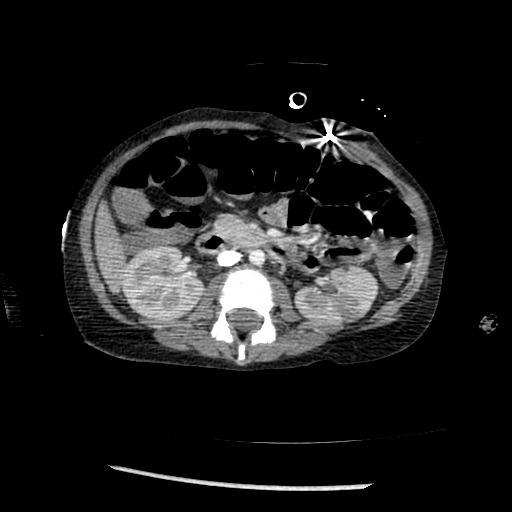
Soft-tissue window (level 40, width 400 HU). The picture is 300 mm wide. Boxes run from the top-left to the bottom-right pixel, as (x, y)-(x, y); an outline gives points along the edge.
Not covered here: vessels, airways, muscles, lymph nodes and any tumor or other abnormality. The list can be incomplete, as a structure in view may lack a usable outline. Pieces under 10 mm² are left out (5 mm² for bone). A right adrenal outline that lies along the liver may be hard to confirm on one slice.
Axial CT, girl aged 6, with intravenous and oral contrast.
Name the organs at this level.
Liver, gallbladder, large intestine, right kidney, duodenum, pancreas, small intestine and left kidney.
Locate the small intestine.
Outline (387, 191) (402, 197) (413, 212) (417, 226) (413, 237) (374, 249) (363, 262) (340, 263) (312, 271) (290, 263) (294, 244) (308, 252) (319, 253) (323, 246) (335, 244) (340, 238) (318, 228) (292, 230) (279, 227) (264, 221) (257, 212) (260, 207) (272, 204) (280, 197) (294, 194) (304, 194) (324, 206) (345, 207).
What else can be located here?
Liver: outline (101, 198) (103, 198) (107, 207) (124, 258) (124, 263) (119, 275) (117, 293) (112, 290) (106, 282) (94, 244) (96, 213)
Gallbladder: outline (115, 186) (131, 188) (144, 194) (151, 206) (151, 212) (140, 223) (127, 224) (120, 220) (115, 211) (112, 201) (112, 190)
Large intestine: outline (199, 127) (208, 127) (217, 134) (235, 131) (252, 138) (272, 136) (283, 142) (328, 150) (344, 159) (379, 169) (389, 179) (388, 185) (359, 201) (339, 205) (323, 203) (303, 191) (278, 193) (273, 190) (268, 194) (254, 191) (247, 199) (240, 199) (213, 187) (201, 204) (201, 215) (206, 223) (190, 240) (183, 244) (157, 243) (128, 254) (122, 243) (123, 232) (145, 222) (155, 208) (186, 211) (188, 204) (170, 196) (160, 186) (141, 188) (118, 184) (116, 176) (119, 169) (150, 142) (166, 135) (187, 136) (190, 130); outline (412, 242) (415, 244) (415, 246) (414, 257) (411, 265) (399, 287) (397, 289) (392, 289) (388, 287) (380, 277) (376, 267) (376, 253) (380, 250) (401, 246)
Right kidney: outline (155, 246) (173, 246) (180, 252) (178, 266) (165, 274) (168, 278) (195, 278) (203, 285) (203, 292) (194, 306) (183, 315) (170, 320) (154, 319) (137, 312) (128, 302) (122, 288) (122, 275) (126, 264) (139, 252)
Duodenum: outline (212, 231) (227, 239) (232, 245) (217, 253) (205, 253) (198, 250) (194, 244) (195, 241) (199, 237); outline (278, 240) (286, 240) (290, 243) (289, 255) (284, 259) (280, 258) (263, 247) (263, 244) (266, 242)
Pancreas: outline (219, 214) (236, 215) (250, 227) (261, 229) (270, 238) (263, 241) (257, 247) (237, 247) (231, 240) (214, 228) (213, 223)
Left kidney: outline (342, 266) (362, 268) (374, 277) (377, 290) (366, 313) (345, 323) (318, 321) (302, 314) (294, 301) (297, 292) (307, 286) (314, 286) (324, 292) (335, 292) (338, 285) (327, 280) (325, 276) (331, 269)
Bones: outline (245, 270) (257, 271) (268, 282) (273, 304) (268, 313) (275, 334) (274, 339) (270, 342) (252, 343) (252, 334) (261, 328) (264, 323) (264, 317) (254, 309) (245, 306) (232, 308) (224, 315) (232, 336) (230, 342) (212, 336) (214, 324) (222, 310) (220, 298) (223, 295) (222, 289) (225, 282) (231, 273); (239, 345)-(244, 359)
Skin surface: (5, 293)-(17, 314); outline (192, 108) (255, 110) (296, 121) (333, 120) (349, 124) (372, 134) (411, 174) (429, 197) (445, 241) (445, 266) (437, 306) (429, 324) (414, 342) (396, 353) (362, 363) (320, 361) (286, 369) (236, 371) (131, 361) (105, 353) (84, 339) (68, 304) (62, 271) (62, 230) (70, 207) (90, 173) (119, 144) (163, 118)